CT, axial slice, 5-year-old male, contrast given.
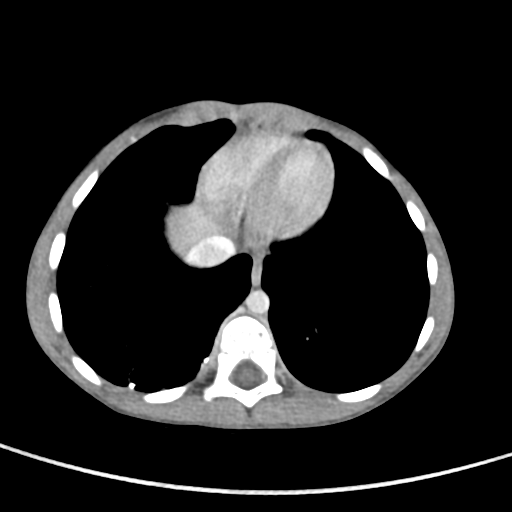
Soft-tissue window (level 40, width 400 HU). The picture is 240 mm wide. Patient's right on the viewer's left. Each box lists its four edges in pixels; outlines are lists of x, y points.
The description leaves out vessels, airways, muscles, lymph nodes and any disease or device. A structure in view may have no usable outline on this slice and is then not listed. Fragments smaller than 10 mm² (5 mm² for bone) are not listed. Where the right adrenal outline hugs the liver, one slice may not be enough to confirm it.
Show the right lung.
Outline (220, 120) (229, 122) (232, 131) (198, 165) (190, 195) (162, 202) (159, 234) (169, 255) (191, 270) (211, 270) (236, 257) (248, 257) (251, 261) (249, 288) (220, 321) (207, 353) (203, 355) (202, 348) (197, 349) (199, 365) (190, 379) (145, 390) (138, 388) (139, 384) (132, 380) (136, 369) (133, 365) (119, 375) (123, 383) (111, 381) (74, 348) (64, 326) (58, 271) (72, 221) (102, 175) (129, 148) (161, 128) (195, 128).
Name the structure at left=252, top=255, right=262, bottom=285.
Esophagus.
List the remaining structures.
- Spinal canal: outline (243, 359) (249, 359) (254, 362) (260, 368) (263, 374) (263, 378) (260, 383) (248, 390) (238, 387) (232, 381) (231, 378) (234, 368)
- Left lung: outline (316, 134) (328, 136) (356, 153) (391, 186) (419, 233) (425, 250) (427, 306) (411, 350) (394, 371) (370, 385) (350, 391) (313, 387) (289, 369) (270, 324) (272, 299) (262, 285) (266, 261) (277, 252) (315, 234) (328, 222) (334, 208) (340, 175) (328, 144)
- Heart: outline (259, 131) (282, 133) (314, 142) (326, 150) (332, 163) (332, 186) (323, 212) (309, 226) (288, 237) (246, 239) (229, 235) (213, 212) (196, 196) (204, 165) (233, 137)
- Liver: outline (195, 200) (213, 214) (221, 226) (223, 233) (211, 234) (198, 240) (185, 256) (180, 257) (174, 252) (168, 240) (165, 225) (166, 215) (173, 206) (192, 204)
- Bones: left=48, top=294, right=61, bottom=331; left=49, top=233, right=64, bottom=268; left=72, top=171, right=97, bottom=206; left=72, top=357, right=100, bottom=384; left=144, top=387, right=185, bottom=403; outline (240, 317) (255, 320) (270, 335) (271, 348) (276, 353) (273, 377) (281, 387) (280, 392) (265, 395) (251, 406) (245, 405) (234, 397) (215, 396) (209, 400) (204, 397) (205, 391) (216, 379) (218, 355) (222, 351) (220, 343) (223, 327) (233, 319) with a hole (247, 357) (262, 368) (268, 379) (253, 389) (243, 390) (230, 383) (227, 377) (233, 367) (241, 359); left=338, top=385, right=380, bottom=402; left=364, top=148, right=388, bottom=176; left=407, top=201, right=424, bottom=230; left=416, top=317, right=433, bottom=350; left=427, top=254, right=437, bottom=283
- Skin surface: outline (199, 100) (279, 102) (340, 124) (360, 135) (382, 155) (415, 192) (429, 214) (443, 244) (452, 275) (451, 325) (432, 361) (397, 393) (374, 408) (339, 423) (295, 429) (155, 425) (124, 415) (88, 393) (48, 357) (34, 336) (26, 308) (28, 266) (38, 237) (65, 191) (90, 160) (128, 126) (168, 108)